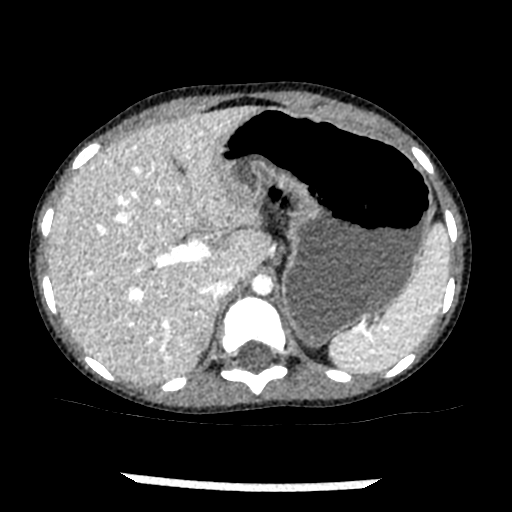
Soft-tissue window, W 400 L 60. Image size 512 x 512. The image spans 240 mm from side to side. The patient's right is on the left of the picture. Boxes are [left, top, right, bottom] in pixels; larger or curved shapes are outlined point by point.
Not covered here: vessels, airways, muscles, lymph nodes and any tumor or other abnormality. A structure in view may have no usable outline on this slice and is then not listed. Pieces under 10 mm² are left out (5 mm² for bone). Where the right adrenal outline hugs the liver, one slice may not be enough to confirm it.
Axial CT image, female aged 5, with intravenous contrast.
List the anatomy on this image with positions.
Liver: outline 236,106 259,107 221,138 214,154 215,165 231,205 238,210 253,209 261,215 260,228 270,236 269,249 259,264 241,279 223,278 215,283 214,293 219,299 211,313 197,363 191,370 149,383 125,379 99,363 78,343 56,303 48,250 57,208 82,169 124,138 156,124
Duodenum: [195, 214, 232, 230]
Right adrenal gland: outline 215,312 216,315 211,338 208,346 204,349 204,344 210,328 212,317
Stomach: outline 265,108 280,108 321,118 382,138 418,166 431,190 431,211 423,249 403,291 379,313 356,321 316,348 296,335 282,300 282,282 291,252 289,226 299,212 298,201 285,185 266,176 255,202 248,208 236,207 217,166 218,147 225,136 246,117
Spinal canal: [238, 342, 272, 369]
Small intestine: [262, 178, 296, 213]
Spleen: outline 438,221 442,222 447,236 448,273 439,309 427,333 409,353 385,369 350,372 338,367 329,354 331,340 342,332 362,331 376,324 399,299 414,277 430,229
Bones: [41, 208, 54, 236]; [42, 276, 56, 313]; [72, 144, 99, 168]; [85, 356, 113, 380]; [162, 377, 186, 391]; outline 280,365 287,370 286,373 281,378 271,379 268,381 258,394 254,393 244,382 228,380 221,374 224,370 232,370 235,368 245,370 253,374 258,374 272,366; outline 246,297 258,298 274,308 284,333 283,352 256,339 249,339 243,343 235,350 235,353 233,351 228,352 224,348 222,338 226,314 230,307 238,300; [326, 369, 350, 382]; [386, 354, 414, 377]; [412, 147, 433, 173]; [441, 278, 454, 312]; [445, 210, 457, 241]
Skin surface: outline 254,82 305,82 348,92 394,116 425,144 455,186 469,225 471,263 461,310 442,345 422,366 391,387 352,403 330,407 274,407 210,415 171,413 134,403 82,373 60,350 42,319 29,270 30,232 37,204 52,176 74,148 140,100 187,86